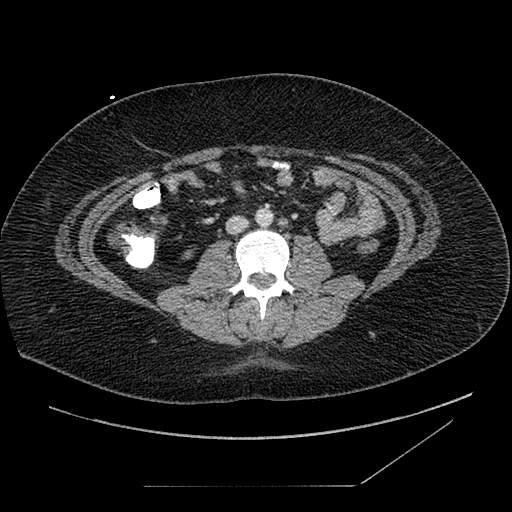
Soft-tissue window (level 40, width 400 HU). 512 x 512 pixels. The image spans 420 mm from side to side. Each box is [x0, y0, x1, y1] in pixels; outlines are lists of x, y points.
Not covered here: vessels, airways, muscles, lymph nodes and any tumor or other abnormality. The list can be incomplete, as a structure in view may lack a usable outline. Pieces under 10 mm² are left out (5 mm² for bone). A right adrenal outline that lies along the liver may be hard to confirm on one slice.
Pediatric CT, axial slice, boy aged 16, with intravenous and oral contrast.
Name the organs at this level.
Small bowel, large bowel and right kidney.
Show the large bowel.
Outline 155,211 163,213 167,220 167,224 159,237 155,263 143,269 132,267 122,256 109,248 106,242 108,228 120,216 138,216 143,218; outline 371,237 376,237 380,241 380,247 372,255 368,257 363,257 357,252 355,247 358,243.
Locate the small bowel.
Outline 172,171 191,172 200,178 205,185 203,187 178,185 177,193 167,193 162,196 156,204 143,210 138,209 132,205 131,199 137,190 155,182; outline 205,158 218,162 231,171 243,183 245,187 245,194 243,196 236,195 232,188 220,177 210,171 203,169 200,165 200,162; outline 263,156 272,156 280,158 285,160 291,166 293,176 291,182 286,187 282,188 278,185 279,173 275,168 260,167 258,165 258,160; outline 315,166 336,169 366,181 375,191 381,204 384,216 381,227 332,246 324,244 318,236 316,212 322,200 332,193 336,194 338,188 333,184 321,188 315,185 311,176.
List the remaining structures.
Right kidney: [181, 250, 193, 261]
Bone: outline 263,230 278,234 287,245 289,257 283,278 290,285 291,290 285,289 278,295 270,297 265,304 265,313 262,316 256,298 245,295 241,290 233,292 232,288 240,281 242,276 236,258 238,243 248,234 with a hole 264,270 272,273 277,279 266,290 259,290 250,284 247,278 252,273
Body surface (skin): outline 275,72 315,76 367,92 418,122 464,162 489,196 510,247 510,290 491,328 457,357 408,379 353,395 292,403 251,399 193,407 160,405 101,391 26,359 14,338 1,290 1,225 20,189 44,155 72,127 114,100 173,84